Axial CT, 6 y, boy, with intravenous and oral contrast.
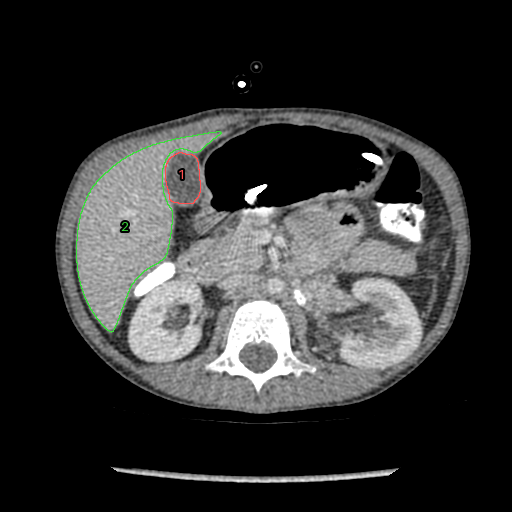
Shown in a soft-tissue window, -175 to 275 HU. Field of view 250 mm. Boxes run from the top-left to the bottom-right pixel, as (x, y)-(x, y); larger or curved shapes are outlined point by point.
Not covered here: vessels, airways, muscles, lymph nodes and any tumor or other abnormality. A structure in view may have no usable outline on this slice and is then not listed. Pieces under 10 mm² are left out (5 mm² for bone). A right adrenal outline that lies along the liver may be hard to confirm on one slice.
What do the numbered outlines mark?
1: gallbladder
2: liver
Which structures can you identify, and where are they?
| Label | Position |
|---|---|
| Liver | outline (216, 131) (221, 133) (200, 151) (176, 149) (165, 160) (162, 185) (172, 210) (167, 253) (134, 281) (113, 331) (107, 330) (90, 309) (77, 271) (77, 229) (90, 189) (113, 165) (133, 152) (159, 142) |
| Right kidney | outline (174, 281) (190, 282) (199, 287) (199, 340) (188, 353) (177, 359) (142, 359) (134, 354) (128, 344) (131, 320) (142, 299) (164, 284) |
| Large intestine | outline (167, 260) (171, 261) (175, 266) (175, 271) (173, 275) (169, 279) (155, 286) (143, 295) (137, 297) (132, 290) (136, 282) (149, 270); outline (390, 146) (399, 146) (411, 151) (423, 171) (426, 227) (424, 238) (419, 242) (409, 241) (384, 231) (372, 214) (370, 197) (386, 168) (387, 148) |
| Gallbladder | (165, 152)-(200, 203) |
| Duodenum | (177, 245)-(232, 280) |
| Stomach | outline (265, 120) (328, 126) (377, 139) (382, 145) (384, 159) (375, 183) (361, 193) (247, 213) (217, 227) (197, 230) (194, 217) (203, 201) (202, 160) (205, 155) (232, 133) |
| Pancreas | (212, 223)-(260, 266); (343, 241)-(415, 274) |
| Spinal canal | (240, 342)-(276, 374) |
| Small intestine | outline (337, 202) (349, 202) (359, 210) (364, 225) (362, 236) (346, 255) (333, 263) (315, 269) (298, 266) (293, 259) (294, 237) (286, 225) (285, 218) (295, 210) |
| Left kidney | outline (361, 280) (382, 280) (396, 285) (407, 297) (419, 319) (422, 336) (419, 345) (394, 363) (381, 366) (361, 365) (346, 361) (340, 355) (339, 345) (343, 336) (371, 334) (378, 323) (377, 308) (371, 303) (359, 300) (353, 291) (355, 284) |
| Skeleton | outline (258, 300) (278, 306) (287, 323) (292, 353) (298, 360) (311, 364) (315, 368) (313, 372) (302, 371) (298, 376) (293, 371) (275, 375) (257, 389) (244, 375) (231, 375) (224, 369) (218, 371) (206, 368) (223, 353) (227, 334) (237, 310) (244, 304) with a hole (254, 340) (269, 342) (277, 352) (276, 361) (263, 373) (250, 371) (238, 359) (238, 353) (244, 344) |
| Outer skin contour | outline (233, 107) (319, 108) (370, 118) (432, 148) (447, 161) (459, 181) (467, 208) (471, 249) (467, 277) (455, 316) (437, 346) (412, 371) (368, 399) (340, 407) (275, 415) (249, 415) (183, 405) (155, 395) (117, 373) (94, 352) (70, 317) (56, 269) (56, 228) (72, 177) (84, 159) (105, 142) (127, 132) (204, 110) |